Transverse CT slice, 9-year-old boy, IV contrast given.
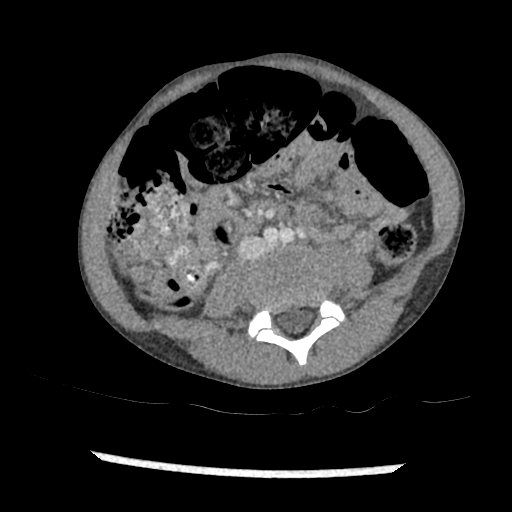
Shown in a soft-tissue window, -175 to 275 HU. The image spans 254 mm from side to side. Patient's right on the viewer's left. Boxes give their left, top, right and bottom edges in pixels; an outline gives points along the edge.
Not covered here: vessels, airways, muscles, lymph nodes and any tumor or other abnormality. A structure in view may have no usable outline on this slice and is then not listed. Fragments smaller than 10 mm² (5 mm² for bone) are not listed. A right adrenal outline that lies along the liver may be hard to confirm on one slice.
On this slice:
Large intestine: outline (239, 65) (274, 66) (307, 74) (321, 85) (319, 104) (311, 120) (293, 140) (248, 174) (226, 185) (206, 186) (188, 192) (185, 217) (165, 242) (163, 262) (191, 294) (193, 303) (187, 309) (175, 312) (152, 308) (137, 296) (102, 236) (103, 216) (112, 180) (133, 133) (145, 120) (218, 74); outline (363, 114) (388, 118) (403, 131) (429, 179) (429, 193) (425, 198) (406, 208) (396, 207) (359, 172) (352, 155) (352, 135); left=375, top=221, right=417, bottom=266
Small intestine: outline (327, 89) (347, 92) (357, 103) (358, 113) (349, 142) (355, 169) (393, 207) (411, 209) (411, 213) (403, 220) (380, 224) (373, 234) (373, 250) (363, 253) (325, 228) (282, 220) (274, 207) (246, 207) (241, 211) (244, 217) (261, 215) (265, 218) (260, 229) (240, 239) (233, 256) (214, 275) (203, 294) (196, 298) (165, 263) (164, 257) (168, 239) (185, 221) (190, 192) (233, 184) (286, 148) (313, 120)
Bones: outline (326, 300) (337, 305) (341, 309) (344, 318) (338, 325) (315, 340) (307, 351) (306, 362) (304, 364) (301, 365) (296, 357) (284, 347) (267, 341) (258, 340) (255, 336) (252, 337) (248, 332) (250, 323) (255, 316) (258, 313) (267, 310) (271, 322) (270, 329) (276, 335) (290, 341) (304, 338) (308, 336) (323, 319) (320, 313) (320, 306)
Skin surface: outline (277, 51) (290, 51) (291, 54) (317, 58) (343, 68) (386, 92) (417, 115) (451, 156) (461, 180) (464, 207) (461, 232) (447, 275) (429, 306) (403, 335) (369, 361) (338, 377) (297, 387) (256, 389) (174, 367) (121, 335) (101, 315) (86, 290) (79, 266) (77, 239) (82, 204) (96, 169) (160, 90) (183, 74) (207, 67) (209, 63)